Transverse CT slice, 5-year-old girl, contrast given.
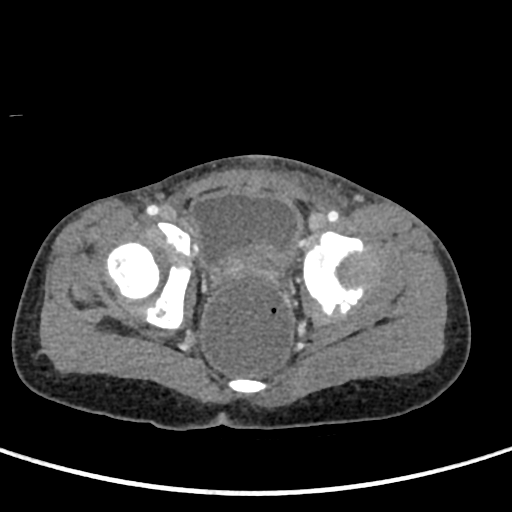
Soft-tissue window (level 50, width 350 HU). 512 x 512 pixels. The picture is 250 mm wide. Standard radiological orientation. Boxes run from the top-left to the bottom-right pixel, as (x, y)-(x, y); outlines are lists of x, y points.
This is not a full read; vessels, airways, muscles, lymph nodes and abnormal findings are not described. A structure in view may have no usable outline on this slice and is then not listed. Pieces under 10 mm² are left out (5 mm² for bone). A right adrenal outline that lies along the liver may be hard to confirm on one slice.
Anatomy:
- Head of the right femur: outline (126, 243) (137, 243) (144, 246) (151, 254) (158, 269) (157, 286) (150, 294) (144, 297) (135, 299) (126, 297) (113, 285) (108, 276) (107, 263) (110, 253) (116, 247)
- Bladder: outline (219, 190) (275, 192) (298, 209) (302, 217) (302, 232) (290, 265) (284, 267) (257, 254) (233, 257) (217, 269) (200, 265) (200, 247) (190, 216) (190, 204) (198, 196)
- Rectum: outline (239, 278) (271, 284) (285, 297) (292, 312) (293, 341) (289, 356) (280, 368) (262, 377) (237, 378) (218, 371) (206, 359) (201, 345) (200, 326) (206, 306) (220, 286)
- Uterus with cervix: outline (248, 256) (262, 258) (273, 264) (278, 269) (281, 275) (278, 284) (255, 276) (237, 276) (228, 280) (224, 280) (224, 270) (232, 260)
- Head of the left femur: (348, 266)-(356, 274)
- Remaining bones: outline (172, 267) (177, 269) (183, 267) (189, 270) (190, 273) (184, 291) (182, 319) (177, 327) (168, 328) (161, 327) (148, 321) (147, 310) (156, 306) (156, 302) (161, 296) (168, 281); outline (159, 223) (171, 224) (188, 235) (188, 255) (177, 250) (176, 247) (168, 241) (167, 236) (159, 227); (230, 380)-(264, 392); outline (326, 232) (356, 238) (362, 244) (361, 250) (349, 251) (338, 262) (333, 271) (338, 283) (346, 291) (361, 289) (361, 295) (354, 304) (349, 305) (345, 312) (342, 312) (340, 305) (337, 303) (331, 313) (328, 314) (318, 300) (312, 296) (304, 279) (306, 256) (315, 246) (320, 244) (321, 237)
- Body surface (skin): outline (247, 154) (281, 156) (333, 172) (399, 204) (429, 227) (453, 261) (469, 313) (469, 352) (454, 382) (432, 402) (402, 415) (281, 431) (212, 428) (166, 432) (73, 409) (32, 391) (22, 381) (14, 364) (12, 328) (31, 264) (52, 228) (70, 212) (94, 200) (144, 186) (204, 162)